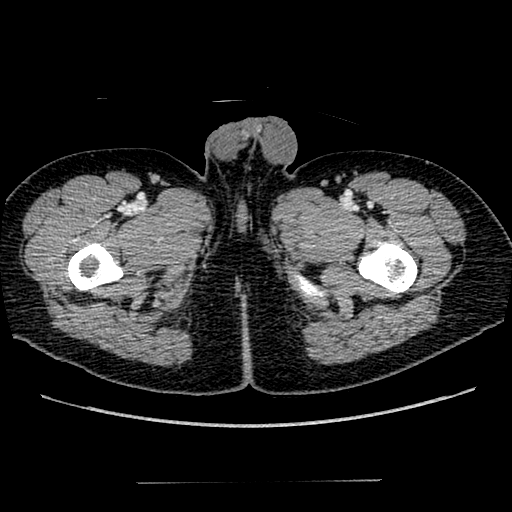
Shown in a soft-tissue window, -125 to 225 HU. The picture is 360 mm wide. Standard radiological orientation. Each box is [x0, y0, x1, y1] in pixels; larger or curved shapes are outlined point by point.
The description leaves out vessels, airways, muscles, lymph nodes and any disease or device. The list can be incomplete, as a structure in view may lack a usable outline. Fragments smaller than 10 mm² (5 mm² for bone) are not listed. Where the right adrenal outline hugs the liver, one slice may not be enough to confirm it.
CT, axial slice, 15-year-old male, with intravenous and oral contrast.
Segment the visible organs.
Gonad (testis): outline 258,116 276,116 288,123 296,138 296,152 290,163 275,164 268,160 258,138 255,136 250,138 246,147 241,149 233,159 220,160 207,154 205,142 208,135 215,129 225,124
Right proximal femur: [68, 243, 122, 289]
Left proximal femur: [359, 243, 416, 292]
Other bones: [299, 276, 315, 293]
Skin surface: outline 256,116 287,120 295,136 297,158 302,162 335,152 383,150 428,160 464,181 510,234 510,295 500,321 469,341 397,376 358,389 310,397 273,397 250,389 216,397 176,397 135,391 106,383 72,365 51,359 15,335 1,295 1,216 10,194 27,176 60,157 106,148 160,150 198,168 204,162 205,139 210,132 229,122